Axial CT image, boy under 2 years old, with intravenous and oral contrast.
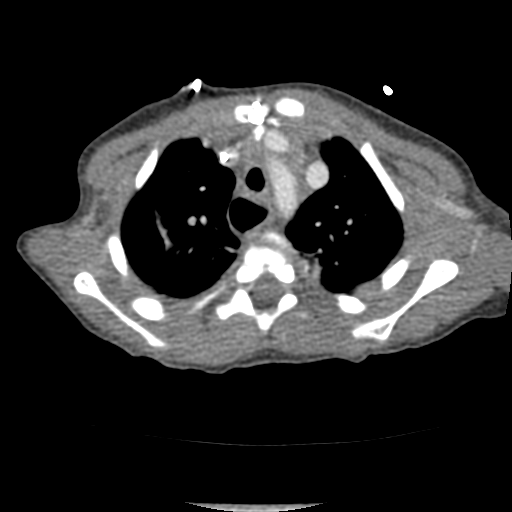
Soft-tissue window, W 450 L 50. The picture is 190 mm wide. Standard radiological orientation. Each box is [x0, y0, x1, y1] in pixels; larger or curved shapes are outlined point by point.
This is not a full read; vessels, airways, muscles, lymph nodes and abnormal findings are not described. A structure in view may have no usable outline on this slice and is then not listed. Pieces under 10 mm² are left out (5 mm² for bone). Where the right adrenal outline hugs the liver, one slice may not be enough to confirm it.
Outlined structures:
- Right lung: outline 194,138 233,174 235,182 225,210 225,221 238,244 223,246 234,257 209,286 192,295 177,297 159,291 135,271 122,242 122,222 128,206 154,172 165,150 174,142 with a hole 200,214 208,219 205,226 198,223 192,227 186,223 190,215 with a hole 157,217 168,229 174,244 167,251 156,227
- Esophagus: outline 238,195 256,198 268,204 275,212 275,216 271,223 257,233 249,236 243,236 236,233 230,224 228,210 232,200 235,196
- Vertebral canal: outline 262,274 272,275 278,281 280,286 280,298 275,304 270,306 259,305 254,300 252,295 252,287 254,281 258,276
- Left lung: outline 335,137 349,142 370,167 395,208 403,230 401,244 385,267 375,277 347,292 329,290 322,282 322,268 318,261 297,249 286,235 286,227 302,203 328,182 330,171 322,155 322,145
- Bone: outline 84,271 87,272 93,278 101,294 110,303 126,317 160,340 163,343 163,345 151,345 141,333 130,325 128,325 102,301 91,295 80,293 74,285 74,279 79,273; [107, 236, 126, 275]; [133, 297, 162, 320]; [135, 150, 157, 187]; [216, 290, 254, 319]; [236, 105, 266, 121]; outline 252,247 268,248 280,253 285,259 285,262 290,264 292,267 294,273 293,280 287,283 280,281 272,272 267,269 268,265 265,264 263,266 262,272 256,278 247,282 239,282 236,278 236,273 244,263 244,256 246,252; outline 288,293 292,294 296,298 295,303 276,316 267,329 261,329 258,326 257,317 264,313 269,316 272,316 276,313 279,310 279,301 283,296; [276, 98, 303, 116]; [340, 295, 364, 313]; outline 436,260 448,260 453,262 457,266 458,272 451,279 421,296 410,305 396,319 385,339 382,340 370,336 354,336 353,331 359,326 375,320 384,319 403,307 414,296 430,265; outline 365,143 368,143 370,145 383,170 403,198 404,204 401,209 394,204 377,174 360,151; [383, 260, 407, 290]
- Body surface (skin): outline 285,82 319,84 350,94 435,137 457,153 486,193 510,213 510,304 500,312 469,323 436,341 402,351 356,360 271,364 222,372 170,367 124,351 84,327 27,264 21,246 30,231 60,219 72,208 77,196 80,160 90,143 139,108 187,86 244,87